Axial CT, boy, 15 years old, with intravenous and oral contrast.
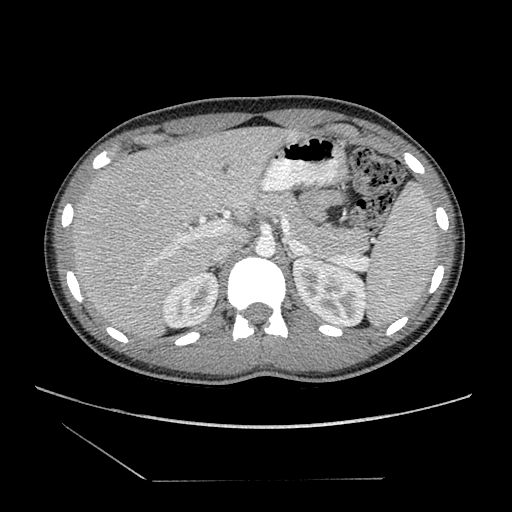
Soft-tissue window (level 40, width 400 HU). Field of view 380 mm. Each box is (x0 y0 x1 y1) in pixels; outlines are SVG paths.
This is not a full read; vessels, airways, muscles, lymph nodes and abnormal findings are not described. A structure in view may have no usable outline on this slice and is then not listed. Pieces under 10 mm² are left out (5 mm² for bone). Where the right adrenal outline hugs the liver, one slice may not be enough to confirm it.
On this slice:
Liver: outline M258 126L292 130L303 135L279 146L265 161L257 180L244 244L168 290L162 301L165 330L161 336L139 338L114 327L92 306L76 273L72 245L73 216L83 191L104 168L128 154Z; area 149.5 cm²
Right kidney: outline M201 273H212L218 283L217 298L209 315L202 322L192 326L176 328L167 326L164 317V299L178 283Z; area 12.8 cm²
Vertebral canal: outline M253 303H261L269 308V314L265 320L260 322H253L246 316L245 309Z
Pancreas: outline M276 193L292 194L305 216L320 229L351 228L364 232L369 237L368 248L361 253L342 257H327L311 251L292 235L289 229L290 222L285 215L280 214L270 219H264L258 214L256 201L263 195Z; area 17.0 cm²
Stomach: outline M314 136L334 139L342 144L347 163V180L340 185L289 191L261 189L260 180L270 158L284 146Z; area 21.1 cm²
Left kidney: outline M303 256H312L359 276L365 289V305L362 318L357 324L342 327L329 323L302 300L296 287L292 268L294 261Z; area 20.5 cm²
Small bowel: outline M316 189H337L346 195V197L340 204L334 205L329 210L322 224H319L312 220L305 213L298 200V196L301 192Z; area 6.1 cm²
Large bowel: outline M356 146H367L382 156L395 158L407 171V176L398 188L380 229L374 234L351 225L347 220L358 196L351 182L348 162V154Z; area 19.6 cm²
Spleen: outline M412 181L422 188L435 218L437 248L433 269L414 305L402 316L378 326L370 323L366 315L370 255L394 204Z; area 39.1 cm²
Bone: outline M68 204L71 206L73 210L72 220L66 226H64L61 222V217L64 208Z; outline M69 271L74 275L77 280L80 295L82 297L80 301L74 297L67 284L66 277Z; outline M102 152L106 153L105 155L109 159V161L105 165L95 168L93 166V161Z; outline M109 327H112L122 333L128 340L126 342H122L112 337L107 331V328Z; outline M193 331L199 335L194 342L184 345L176 344L175 342L178 338Z; outline M242 259L270 261L280 269L285 284L284 297L279 307L287 329L285 337L266 332L265 328L270 325L269 318L273 313V309L267 304L255 301L242 309H238L230 303L227 294L228 278L234 265Z; outline M238 315L247 320L248 326L253 330V332L245 338H237L235 340L232 334L236 317Z; outline M325 324L339 328L341 330V334L338 336H329L322 333L319 330V328L320 326Z; outline M402 317L407 318L406 322L398 330L391 334H388L386 332L389 326Z; outline M406 153L412 155L422 165L424 169L422 173L415 172L406 163L404 158Z; outline M438 266L443 267V275L438 286L431 292L429 290L431 285V278Z; outline M439 207L444 210L448 218V226L446 229L440 227L436 220L435 213Z
Body surface (skin): outline M288 94L334 98L370 108L406 132L437 163L457 201L464 234L461 272L440 318L420 341L389 363L362 375L325 383L263 376L228 385H185L125 371L98 355L76 334L62 314L50 287L44 259V234L50 208L72 167L102 136L141 114L208 98Z